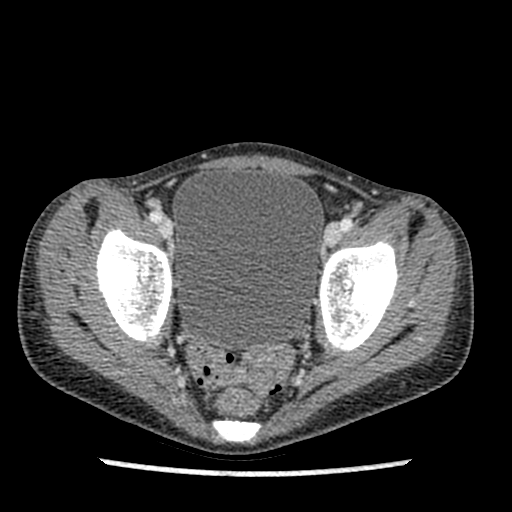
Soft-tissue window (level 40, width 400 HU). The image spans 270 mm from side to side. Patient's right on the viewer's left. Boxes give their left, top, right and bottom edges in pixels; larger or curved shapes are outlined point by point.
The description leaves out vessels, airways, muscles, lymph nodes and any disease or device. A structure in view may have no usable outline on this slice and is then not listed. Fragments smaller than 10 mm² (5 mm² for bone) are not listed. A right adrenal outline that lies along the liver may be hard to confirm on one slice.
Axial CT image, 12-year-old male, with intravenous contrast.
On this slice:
| Organ or tissue | Where |
|---|---|
| Urinary bladder | outline (220, 169) (262, 170) (298, 178) (314, 191) (321, 205) (322, 227) (311, 305) (300, 328) (283, 341) (252, 349) (226, 349) (198, 337) (182, 321) (174, 196) (192, 175) |
| Large intestine | outline (190, 337) (216, 348) (240, 354) (278, 344) (288, 344) (294, 350) (294, 360) (281, 391) (270, 399) (263, 400) (252, 388) (240, 383) (227, 383) (215, 390) (208, 390) (198, 384) (188, 367) (185, 345) |
| Rectum | left=214, top=387, right=259, bottom=417 |
| Skeleton | outline (118, 229) (129, 238) (150, 244) (163, 252) (169, 266) (171, 293) (163, 323) (156, 335) (148, 335) (144, 340) (129, 336) (120, 327) (99, 287) (96, 266) (98, 254) (106, 235); left=214, top=420, right=259, bottom=441; outline (378, 242) (390, 246) (394, 254) (397, 277) (389, 303) (363, 342) (350, 350) (336, 347) (326, 337) (320, 304) (325, 265) (333, 254) (342, 249) (367, 247) |
| Outer skin contour | outline (236, 142) (272, 143) (311, 154) (375, 182) (426, 196) (456, 221) (471, 255) (474, 323) (469, 352) (453, 378) (417, 399) (331, 433) (260, 455) (223, 457) (186, 447) (112, 417) (55, 388) (33, 369) (20, 341) (17, 294) (28, 236) (47, 205) (64, 191) (86, 180) (134, 174) (194, 152) |